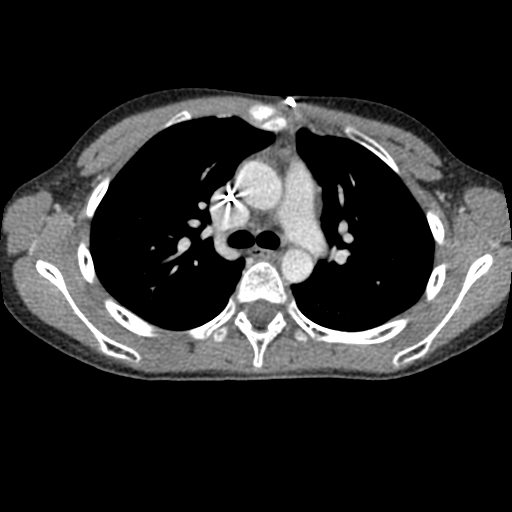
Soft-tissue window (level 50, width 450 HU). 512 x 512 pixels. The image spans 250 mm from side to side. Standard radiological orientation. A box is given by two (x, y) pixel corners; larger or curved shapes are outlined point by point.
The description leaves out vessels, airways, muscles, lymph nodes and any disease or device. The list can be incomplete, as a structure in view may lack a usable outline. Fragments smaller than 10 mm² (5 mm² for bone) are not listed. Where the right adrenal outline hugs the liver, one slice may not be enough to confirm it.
Pediatric CT, axial slice, female aged 7, IV and oral contrast given.
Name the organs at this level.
Right lung, esophagus, spinal canal and left lung.
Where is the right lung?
Outline (205, 116) (237, 116) (256, 128) (272, 132) (275, 140) (244, 159) (209, 201) (210, 221) (201, 235) (211, 238) (215, 250) (224, 258) (244, 260) (233, 293) (224, 308) (205, 323) (188, 330) (169, 330) (144, 320) (120, 304) (102, 286) (89, 249) (90, 222) (112, 179) (144, 143) (169, 126) with a hole (184, 237) (190, 244) (180, 252) (177, 244); (228, 232)-(246, 249).
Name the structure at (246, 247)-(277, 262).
Esophagus.
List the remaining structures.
- Spinal canal: (247, 300)-(274, 326)
- Left lung: outline (302, 128) (318, 136) (346, 138) (374, 154) (405, 185) (423, 212) (431, 232) (433, 262) (420, 297) (405, 310) (373, 327) (346, 331) (321, 325) (300, 310) (292, 292) (292, 286) (306, 280) (320, 260) (341, 265) (351, 253) (347, 248) (331, 245) (322, 229) (322, 188) (296, 147) (296, 133) with a hole (342, 219) (348, 223) (348, 230) (354, 237) (350, 244) (345, 243) (337, 232) (337, 225)
- Bones: outline (38, 260) (50, 263) (58, 269) (62, 275) (66, 289) (73, 302) (87, 320) (98, 331) (111, 340) (131, 348) (138, 354) (139, 358) (134, 365) (129, 365) (125, 358) (109, 355) (100, 349) (97, 338) (74, 312) (62, 292) (47, 278) (41, 275) (36, 269) (36, 263); (77, 244)-(93, 281); (85, 179)-(107, 215); outline (110, 300) (139, 318) (149, 328) (148, 331) (150, 335) (139, 335) (129, 330) (118, 322) (110, 314) (106, 307) (106, 303); (172, 111)-(188, 123); outline (230, 300) (233, 302) (234, 305) (233, 313) (230, 317) (212, 330) (209, 335) (201, 339) (196, 337) (192, 331) (211, 321) (219, 315) (226, 308); (217, 326)-(229, 338); outline (240, 312) (242, 312) (245, 315) (250, 323) (250, 329) (258, 334) (267, 332) (268, 325) (279, 313) (281, 314) (285, 323) (281, 329) (265, 345) (262, 355) (262, 363) (258, 367) (254, 365) (253, 362) (255, 356) (253, 346) (247, 336) (235, 322); (238, 262)-(285, 302); (250, 106)-(273, 119); (263, 118)-(285, 129); outline (293, 301) (295, 307) (292, 307) (291, 310) (298, 317) (299, 311) (315, 324) (331, 330) (348, 333) (364, 332) (397, 320) (403, 320) (404, 326) (392, 337) (377, 343) (350, 344) (337, 341) (317, 341) (301, 328) (290, 313) (289, 308); outline (348, 126) (359, 130) (363, 135) (368, 134) (373, 138) (379, 146) (384, 148) (385, 151) (394, 161) (397, 170) (391, 167) (365, 145) (351, 139) (345, 131) (345, 129); outline (486, 254) (489, 254) (492, 257) (491, 265) (487, 271) (477, 278) (468, 288) (458, 307) (431, 340) (426, 351) (416, 358) (404, 361) (404, 365) (402, 367) (398, 364) (396, 365) (393, 360) (399, 352) (421, 342) (442, 321) (457, 299) (470, 266) (478, 258); (427, 213)-(444, 242); (427, 265)-(445, 299)
- Skin surface: outline (181, 87) (270, 95) (360, 98) (396, 108) (425, 125) (459, 158) (490, 176) (500, 187) (510, 208) (510, 301) (496, 330) (475, 346) (428, 369) (382, 380) (136, 379) (92, 367) (32, 334) (18, 322) (1, 299) (1, 211) (23, 184) (54, 164) (104, 114) (138, 96)